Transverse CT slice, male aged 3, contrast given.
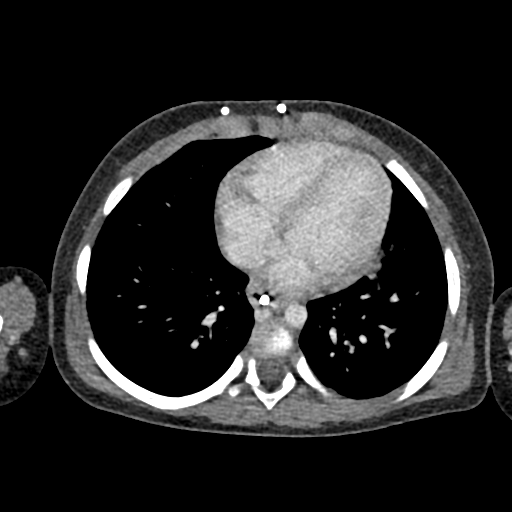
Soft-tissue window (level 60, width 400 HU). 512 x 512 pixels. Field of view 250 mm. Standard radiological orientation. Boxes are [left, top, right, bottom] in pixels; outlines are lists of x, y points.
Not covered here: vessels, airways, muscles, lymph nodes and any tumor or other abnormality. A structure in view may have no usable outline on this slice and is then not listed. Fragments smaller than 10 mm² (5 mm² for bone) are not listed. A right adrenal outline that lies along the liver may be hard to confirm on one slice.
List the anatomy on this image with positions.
| Label | Position |
|---|---|
| Right lung | outline 249,136 266,138 269,144 232,165 218,182 213,198 213,232 219,253 247,277 242,291 253,311 249,336 229,366 208,385 182,395 158,393 117,369 96,340 88,314 88,270 92,251 106,219 147,172 191,142 235,140 with a hole 220,303 226,309 212,326 210,340 207,329 199,322 with a hole 199,333 204,337 192,350 189,343 |
| Heart | outline 296,139 332,141 358,150 381,167 389,182 388,210 370,265 347,284 321,294 301,293 279,281 242,270 223,254 217,237 218,193 230,170 266,148 |
| Esophagus | outline 257,280 275,282 286,287 291,292 291,301 281,309 256,309 251,305 248,299 247,289 251,283 |
| Vertebral canal | outline 269,356 278,358 284,365 284,374 282,378 275,382 263,381 258,376 257,372 259,362 262,359 |
| Left lung | outline 391,175 419,203 439,242 447,282 443,325 432,352 406,381 381,395 349,397 319,379 308,363 299,339 308,319 307,305 310,301 344,290 361,278 374,279 381,269 385,255 383,241 392,207 with a hole 380,324 394,330 388,338 388,347 with a hole 332,326 337,331 335,344 327,333 |
| Bone | [76, 247, 89, 289]; outline 91,341 96,344 110,364 128,380 145,390 172,398 187,396 204,390 216,382 238,357 242,361 242,366 239,372 221,392 186,407 164,409 135,397 117,385 96,362 90,350 89,345; [104, 179, 130, 212]; [229, 387, 238, 395]; outline 250,361 253,361 255,364 255,373 258,379 258,388 266,394 271,394 278,391 281,388 285,377 288,374 290,374 293,377 294,382 292,387 270,407 268,407 259,398 254,388 246,379 248,373 248,364; [270, 329, 290, 350]; [297, 359, 321, 389]; outline 391,161 395,161 399,164 410,176 423,195 425,199 425,204 422,204 406,185 389,168 388,164; outline 443,342 446,345 445,352 441,362 433,374 413,393 400,399 408,383 422,368 436,348; outline 448,250 452,253 459,272 459,302 457,308 454,311 451,310 448,300 448,277 446,271 446,252 |
| Body surface (skin) | outline 204,100 339,102 400,126 439,157 475,211 487,240 497,280 511,290 510,415 494,403 485,402 454,413 348,435 260,437 206,433 155,425 99,409 81,399 51,369 42,373 22,395 1,403 1,267 18,266 39,273 46,271 52,264 62,231 80,193 110,149 151,116 175,106 |